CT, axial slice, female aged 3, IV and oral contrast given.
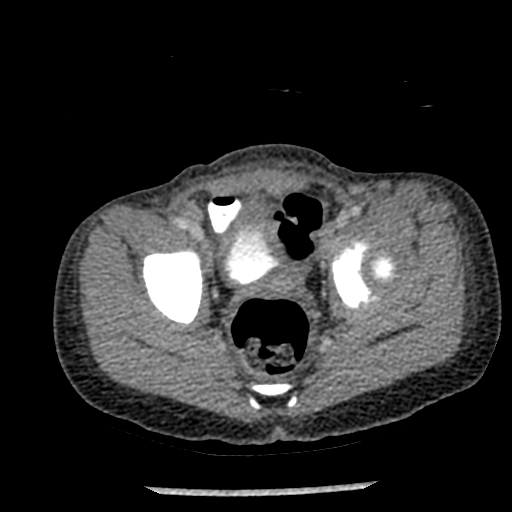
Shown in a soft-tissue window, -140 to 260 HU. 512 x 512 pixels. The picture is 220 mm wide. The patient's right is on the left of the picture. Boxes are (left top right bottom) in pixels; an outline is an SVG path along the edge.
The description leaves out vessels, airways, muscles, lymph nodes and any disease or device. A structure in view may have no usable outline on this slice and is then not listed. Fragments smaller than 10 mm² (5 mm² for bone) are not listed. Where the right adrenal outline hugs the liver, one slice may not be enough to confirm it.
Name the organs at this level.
Small intestine, large intestine, urinary bladder, rectum and left proximal femur.
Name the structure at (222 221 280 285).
Urinary bladder.
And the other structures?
- Small intestine: (207 194 242 234)
- Large intestine: outline M291 190L313 192L323 196L327 201V217L319 235L317 251L309 261L304 263L290 261L281 250L273 232L274 206L286 192Z
- Rectum: outline M247 294L298 298L311 311L314 321L311 353L302 369L289 379L251 380L236 368L224 322L233 302Z
- Left proximal femur: (372 258 394 279)
- Other bones: outline M181 251H190L197 256L202 279L197 312L188 323L170 319L156 307L149 296L143 277L144 259L147 256L154 253L165 254Z; (253 384 289 394); (332 243 368 307)
- Skin surface: outline M268 143L302 146L357 170L437 174L457 183L473 198L491 237L501 296L498 334L481 374L459 393L407 418L374 429L312 442L235 446L186 441L153 433L96 409L78 394L68 380L59 361L53 335L56 277L72 233L87 216L115 198L159 184L187 168L231 151Z